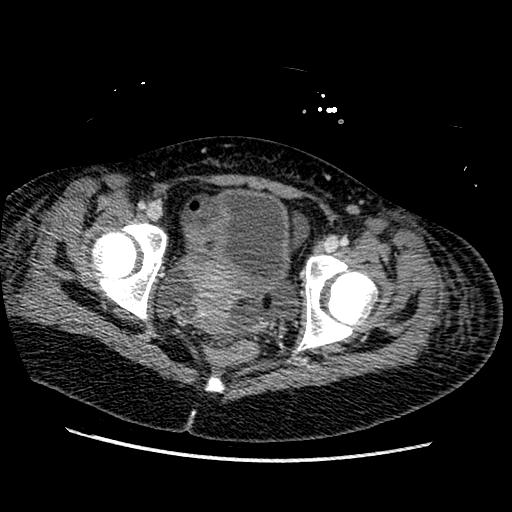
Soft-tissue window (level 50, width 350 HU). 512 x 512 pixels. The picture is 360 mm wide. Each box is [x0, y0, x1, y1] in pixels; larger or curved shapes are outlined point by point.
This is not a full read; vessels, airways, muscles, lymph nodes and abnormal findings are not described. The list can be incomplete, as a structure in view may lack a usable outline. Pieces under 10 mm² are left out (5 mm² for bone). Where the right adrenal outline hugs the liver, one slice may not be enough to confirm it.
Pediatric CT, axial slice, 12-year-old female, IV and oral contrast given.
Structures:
Right femoral head at [93, 233, 134, 278]. The gonads (ovaries) are at [157, 267, 186, 322]; [283, 284, 299, 321]. Large intestine: [180, 193, 208, 253]. Uterus and cervix: outline 205,260 226,264 235,269 243,279 243,290 236,305 225,322 217,327 209,326 203,322 195,302 194,268 198,263. Rectum: [202, 340, 260, 367]. Urinary bladder at outline 232,191 270,196 283,210 286,224 283,264 277,273 265,280 255,281 238,269 226,254 228,209 225,196. The left femoral head is at [329, 273, 376, 323]. The other bones are at outline 144,223 160,229 165,234 166,239 161,263 148,293 145,308 146,315 142,318 122,307 107,295 100,284 100,279 103,277 125,279 136,274 141,269 144,258 141,246 131,234 123,229 128,225; [207, 378, 222, 391]; outline 319,255 331,256 342,261 347,266 344,271 338,272 325,280 319,293 319,308 334,321 343,322 346,326 349,326 352,332 337,341 298,349 304,337 305,323 307,321 306,265 310,258. Skin surface at outline 210,136 261,138 307,152 344,171 385,199 467,241 491,270 503,310 497,339 481,368 452,393 380,427 321,441 269,445 231,445 137,427 88,409 37,382 20,354 1,295 1,217 10,195 23,184 48,172 119,162 164,146.